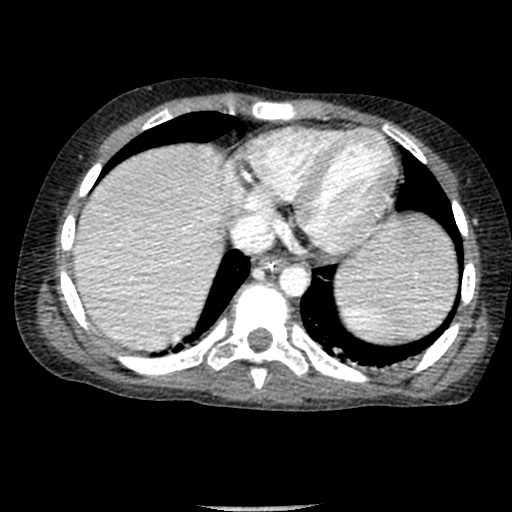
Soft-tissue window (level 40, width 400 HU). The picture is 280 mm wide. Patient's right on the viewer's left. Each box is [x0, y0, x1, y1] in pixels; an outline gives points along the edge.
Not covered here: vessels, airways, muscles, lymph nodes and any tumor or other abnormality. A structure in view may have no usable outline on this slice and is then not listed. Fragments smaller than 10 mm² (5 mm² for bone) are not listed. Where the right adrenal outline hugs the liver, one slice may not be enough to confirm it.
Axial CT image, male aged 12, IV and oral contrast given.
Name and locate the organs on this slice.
| Organ or tissue | Where |
|---|---|
| Vertebral canal | outline 257,328 264,328 271,335 271,343 264,350 252,349 248,344 249,334 |
| Right lung | outline 192,112 219,112 233,116 237,121 229,131 208,141 187,140 155,145 133,153 106,171 104,170 108,162 139,135 151,128; outline 231,250 239,251 248,259 249,272 215,320 204,331 200,331 197,329 198,322 206,305 214,279 224,256 |
| Left lung | outline 327,266 334,268 330,281 337,317 343,328 353,337 375,346 394,347 420,340 438,329 439,335 419,352 382,366 361,364 351,359 337,346 328,350 308,333 300,312 300,300 312,282 313,270; outline 405,150 428,169 448,199 453,219 461,238 461,257 458,256 456,246 449,233 436,219 423,211 396,206 399,189 405,181 402,159 402,153 |
| Heart | outline 316,122 351,122 377,129 393,146 398,164 395,185 382,217 354,248 332,259 306,250 268,222 259,212 238,163 240,148 252,134 273,126 |
| Esophagus | [267, 261, 276, 271] |
| Liver | outline 187,143 210,144 227,158 234,191 225,244 201,311 189,331 163,349 131,348 103,334 86,311 73,265 78,223 93,190 117,166 151,149; outline 403,211 419,212 435,220 450,240 457,265 455,291 447,312 431,330 405,343 398,340 387,316 379,309 356,302 339,303 335,298 335,281 340,265 389,215 |
| Stomach | outline 351,306 366,306 379,311 389,324 392,332 391,338 382,343 372,343 349,331 345,327 342,320 342,311 345,308 |
| Bone | outline 62,272 65,273 74,285 84,312 84,321 86,323 85,327 78,322 69,308 67,302 64,299 64,294 61,289 60,281; outline 69,216 71,216 74,220 74,237 71,246 68,249 64,249 61,244 61,233 63,225; [79, 164, 100, 195]; outline 224,319 226,321 224,334 211,344 202,355 201,361 196,365 156,375 136,371 125,365 120,359 124,357 156,359 183,352 198,345 207,338; [143, 110, 171, 129]; outline 256,285 273,292 285,301 288,310 283,323 286,329 285,339 300,353 307,364 307,369 303,373 298,375 278,359 256,360 252,356 234,359 219,369 215,369 208,363 208,356 214,345 224,342 233,335 238,299 246,289 with a hole 257,327 266,328 273,338 271,346 261,354 255,354 247,342 248,333; [251, 369, 266, 388]; outline 258,102 266,102 273,104 289,104 292,108 291,111 293,115 287,119 282,117 278,117 275,119 257,117 253,112 253,107; outline 295,325 299,327 327,355 341,364 357,371 363,377 363,379 361,381 346,380 324,374 318,370 313,365 307,353 302,348 293,343 292,328; outline 390,124 398,126 406,133 408,138 422,153 425,158 424,162 384,130 384,125; outline 455,325 457,325 457,333 447,349 432,364 423,369 418,370 417,367 422,361 429,348 446,330; [452, 202, 467, 235]; outline 468,264 471,264 474,268 475,282 472,297 468,302 466,302 462,297 462,280 464,270 |
| Body surface (skin) | outline 185,77 223,78 296,92 357,93 391,98 433,114 467,140 487,168 510,217 511,271 510,299 493,350 466,398 451,405 370,406 329,411 268,411 187,401 134,399 59,377 32,356 17,327 14,285 26,224 50,166 71,135 113,98 140,86 |